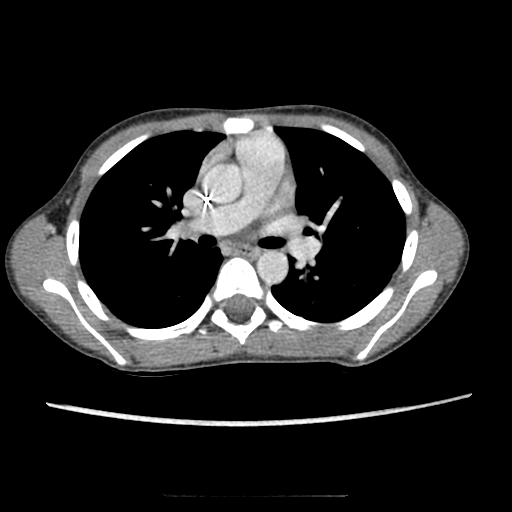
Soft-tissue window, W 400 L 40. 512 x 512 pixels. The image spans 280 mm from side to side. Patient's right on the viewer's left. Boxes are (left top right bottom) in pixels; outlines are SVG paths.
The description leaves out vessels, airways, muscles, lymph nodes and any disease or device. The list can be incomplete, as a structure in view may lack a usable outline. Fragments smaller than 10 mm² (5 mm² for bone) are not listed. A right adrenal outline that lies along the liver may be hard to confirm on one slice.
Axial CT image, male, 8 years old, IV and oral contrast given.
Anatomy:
Right lung: outline M184 131L214 132L223 137L203 156L195 180L181 196V204L171 206L173 212H178V218L163 233L145 241L169 240V258L181 240L197 244L202 236H210L215 241L211 247L219 250L221 262L203 300L188 317L164 327H141L116 315L90 286L80 262V221L96 185L127 154L151 138Z with a hole M167 185L172 189L170 202L165 195Z with a hole M151 199L162 201L164 208H156Z with a hole M142 225H150L153 229L141 232L139 228Z. The spinal canal is at (225 294 251 320). Esophagus at (232 241 259 259). Left lung: (261 237 282 247); outline M278 128H307L324 132L361 152L390 184L403 213L405 239L399 262L388 281L360 309L337 321H314L303 314L297 315L272 292L274 286L286 279L291 269L299 272V280L306 284L310 282L309 275L324 246L323 236L344 199L340 194L319 223L298 211L294 166L286 143L276 131Z. Skeleton at outline M47 279H54L61 282L66 287L81 316L124 359V363H119L111 352L83 325L72 305L67 299L57 293L47 291L44 288L43 283Z; (66 222 78 263); outline M80 282L84 283L93 292L100 304L102 311L107 318L106 319L99 318L84 301L78 288V284Z; outline M141 136H145V138L129 150L108 169L103 172H100V168L112 154L127 143Z; outline M206 297L210 299L211 304L200 322L189 332H183L173 338H167L163 340L142 339L133 335L130 332L131 329H162L179 324L192 316L203 304Z; outline M257 307L261 308L263 311L265 315L264 318L248 334L243 343H240L235 336H233L212 320L214 312L216 310H220L227 318L226 320L228 323L234 326L247 325L251 322V317Z; (214 258 262 300); (224 118 253 133); outline M268 294L284 309L295 316L301 317L311 323L307 324L301 330L290 327L269 307L266 302V297Z; (270 321 281 331); outline M323 126H332L345 132L356 139L363 146V149H358L340 137L326 131L322 127Z; outline M387 289L391 290L392 293L385 305L376 315L359 327L352 329L342 328L344 321L364 308Z; outline M428 270H433L437 274L435 280L429 285L421 287L412 295L400 316L381 333L366 355L362 358H359L357 356L358 354L368 345L379 328L389 321L401 309L411 287L419 275L422 272Z; outline M395 181L399 182L408 193L412 204V208L409 212L403 209L396 196L393 188V183Z; (402 231 418 269). The outer skin contour is at outline M299 104L342 110L377 128L391 141L418 179L454 213L465 230L468 255L457 285L434 317L400 347L373 363L353 367L326 363H254L188 371L124 373L67 345L17 297L3 265L10 238L20 224L59 189L83 152L104 131L131 116L164 108L243 109Z.